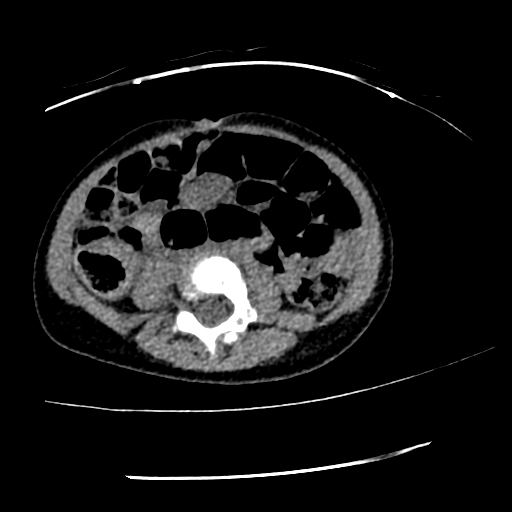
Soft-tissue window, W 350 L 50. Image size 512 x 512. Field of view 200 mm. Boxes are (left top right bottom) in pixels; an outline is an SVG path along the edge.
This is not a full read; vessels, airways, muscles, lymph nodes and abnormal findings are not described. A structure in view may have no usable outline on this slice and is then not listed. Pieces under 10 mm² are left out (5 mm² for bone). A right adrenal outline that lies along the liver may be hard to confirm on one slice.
Axial CT image, boy under 2 years old.
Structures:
Small intestine at outline M208 129L243 130L289 140L314 152L335 171L358 200L366 223L363 256L351 278L330 268L319 273L304 272L285 292L236 244L206 247L174 258L145 256L135 273L116 251L76 244V225L82 205L91 188L112 164L141 148Z with a hole M124 222L133 223L145 232L142 254L132 253L114 235V230Z. Large intestine: (74 249 132 302); (116 225 143 252); (288 270 349 312). The bones are at outline M211 256H221L236 266L245 285V297L256 314V318L249 321L242 331L235 333L234 340L227 342L224 340L227 333L219 334L214 341L213 352L195 334L179 329L176 323L179 313L184 310L191 313L204 327L214 328L227 320L234 312V304L223 293H204L190 299L184 294L187 284L193 279L196 264L205 257Z. Skin surface: outline M240 114H267L306 128L350 156L373 183L391 228L393 273L387 296L369 326L340 355L312 371L287 379L247 385L194 383L150 375L91 359L57 343L44 329L36 309L34 260L48 217L68 185L101 152L145 124L160 120H220Z.